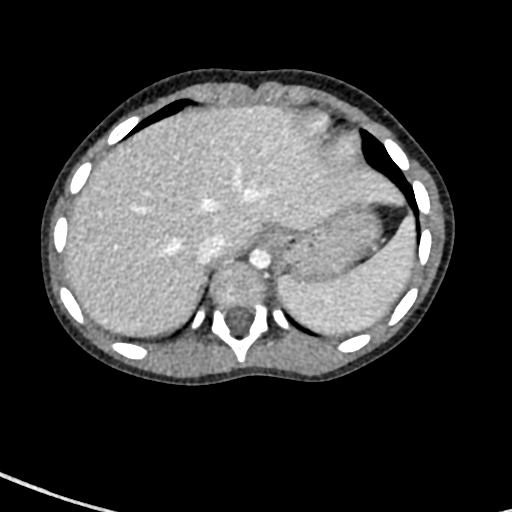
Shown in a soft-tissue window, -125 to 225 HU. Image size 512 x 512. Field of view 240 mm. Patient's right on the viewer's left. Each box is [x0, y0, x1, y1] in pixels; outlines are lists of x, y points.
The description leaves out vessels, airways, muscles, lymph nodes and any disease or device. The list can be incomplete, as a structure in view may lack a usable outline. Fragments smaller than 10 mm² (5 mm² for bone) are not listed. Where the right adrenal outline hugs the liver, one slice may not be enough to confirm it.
Transverse CT slice, girl aged 5, with contrast.
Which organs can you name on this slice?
Spinal canal, right lung, left lung, heart, esophagus, liver, spleen and stomach.
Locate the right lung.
Outline 178,101 186,102 176,111 142,125 146,120 163,108.
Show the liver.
Outline 229,104 295,108 299,126 311,140 341,159 354,160 361,156 371,169 400,191 404,204 357,201 306,230 271,222 247,251 225,257 209,270 195,310 177,329 161,336 139,337 102,327 78,303 65,271 68,225 80,193 100,161 134,134 186,110; about 96.0 cm² on this slice.
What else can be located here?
- Spinal canal: outline 235,307 246,308 253,315 253,319 247,332 242,336 234,334 225,322 225,313 228,310
- Left lung: outline 364,132 370,134 385,149 392,162 399,169 405,181 411,188 412,197 414,200 413,206 411,205 406,194 398,184 383,171 375,167 367,159 364,149 364,138 362,136; about 2.4 cm² on this slice
- Heart: outline 307,108 315,108 325,111 330,118 330,124 336,128 355,128 360,141 360,153 355,157 337,155 308,135 300,121 301,114; about 3.8 cm² on this slice
- Esophagus: outline 269,225 281,228 286,231 286,239 281,245 275,247 268,246 260,239 260,235 263,230; about 1.0 cm² on this slice
- Spleen: outline 410,214 414,226 413,272 406,288 383,318 360,331 329,335 304,326 283,306 277,292 279,276 287,274 297,281 313,283 347,272 376,255; about 17.4 cm² on this slice
- Stomach: outline 358,204 373,207 382,224 378,244 364,258 333,275 307,280 299,279 281,263 278,251 287,242 290,231 313,230 343,210; about 11.1 cm² on this slice
- Skeleton: [54, 218, 67, 251]; [60, 288, 82, 322]; [70, 163, 90, 193]; [108, 117, 137, 143]; [113, 343, 146, 359]; [193, 312, 203, 327]; outline 257,305 265,309 265,323 267,328 264,331 260,332 249,345 245,351 243,360 240,361 232,347 212,330 214,314 218,311 223,316 224,323 229,330 229,335 232,338 240,341 250,334 249,330 256,315; [274, 310, 287, 327]; [339, 335, 369, 352]; [385, 139, 408, 169]; [389, 288, 417, 324]; [413, 181, 429, 213]; [419, 230, 431, 264]
- Outer skin contour: outline 205,68 297,69 344,81 382,105 420,145 439,172 454,216 449,263 417,325 402,341 373,361 347,374 322,381 250,376 202,385 164,383 131,375 100,361 80,347 58,320 44,285 40,233 44,208 61,169 82,140 132,95 169,76